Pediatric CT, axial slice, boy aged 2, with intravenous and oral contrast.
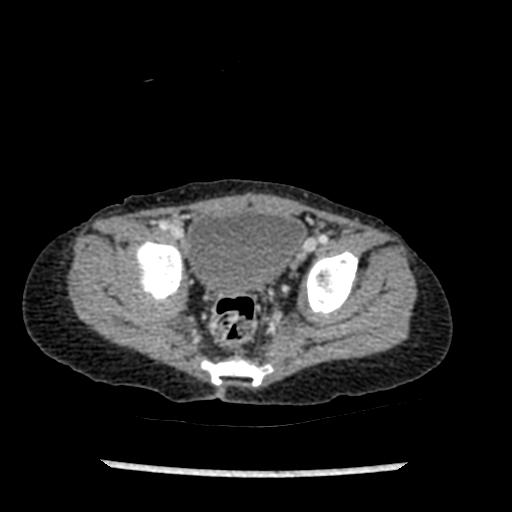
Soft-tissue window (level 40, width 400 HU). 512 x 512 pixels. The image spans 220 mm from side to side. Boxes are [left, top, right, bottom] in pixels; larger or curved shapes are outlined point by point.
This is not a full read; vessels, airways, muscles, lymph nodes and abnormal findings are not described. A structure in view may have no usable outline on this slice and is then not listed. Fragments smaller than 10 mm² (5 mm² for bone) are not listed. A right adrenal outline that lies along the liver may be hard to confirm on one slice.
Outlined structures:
The urinary bladder is at outline 245,213 276,213 298,221 305,231 293,255 278,273 250,289 232,290 203,282 194,271 188,252 190,226 202,217. The rectum is at [210, 292, 259, 347]. Skeleton at [137, 242, 181, 299]; outline 204,360 212,364 242,360 257,368 269,365 273,369 273,371 271,373 266,374 261,379 261,382 255,386 252,384 252,377 248,375 235,374 219,375 218,378 221,382 219,384 216,384 211,380 210,372 201,366; [307, 252, 357, 313]. Outer skin contour at outline 222,179 262,180 296,186 368,213 397,232 434,273 449,305 451,340 437,365 417,379 389,390 315,405 181,402 144,389 91,379 53,359 34,342 23,316 24,287 36,258 53,239 101,209 126,198 191,182.